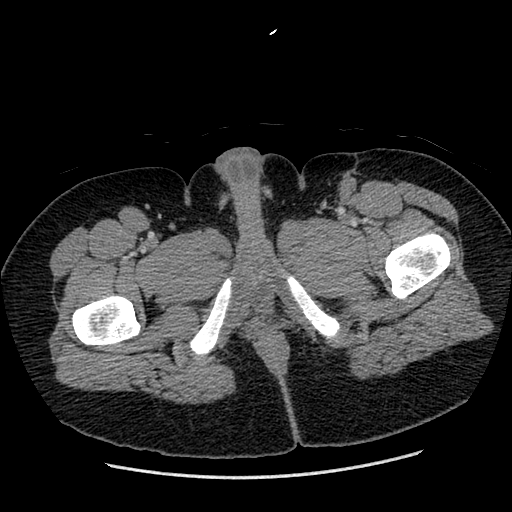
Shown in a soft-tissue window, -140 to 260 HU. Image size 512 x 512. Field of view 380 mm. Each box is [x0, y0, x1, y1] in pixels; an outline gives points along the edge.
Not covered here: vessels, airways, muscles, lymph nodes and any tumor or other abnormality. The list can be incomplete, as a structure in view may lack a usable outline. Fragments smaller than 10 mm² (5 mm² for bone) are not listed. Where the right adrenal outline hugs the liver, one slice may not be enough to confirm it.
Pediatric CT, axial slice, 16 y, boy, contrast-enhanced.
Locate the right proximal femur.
Outline 118,296 131,302 132,313 139,329 134,334 110,345 92,346 83,343 78,337 73,323 73,316 76,310 91,303.
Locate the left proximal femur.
Outline 431,234 439,235 444,240 449,252 448,264 430,281 410,294 398,297 385,270 388,256 408,242.
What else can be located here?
Other bones: outline 227,280 231,283 229,287 229,297 225,308 223,321 217,334 217,339 208,351 204,353 197,353 192,348 191,342 206,322 214,306 216,297 223,284; outline 290,277 293,278 302,287 309,298 325,314 333,318 337,322 337,329 332,335 326,335 322,333 314,326 306,316 292,292 291,286 288,282 288,279
Skin surface: outline 237,147 276,154 298,166 316,156 333,152 361,152 376,148 421,152 454,168 491,203 510,228 510,293 487,363 470,394 458,407 412,429 368,443 345,447 298,447 282,455 249,459 166,457 117,447 77,432 54,412 20,354 1,292 1,267 22,233 55,198 89,178 151,166 189,176 227,150